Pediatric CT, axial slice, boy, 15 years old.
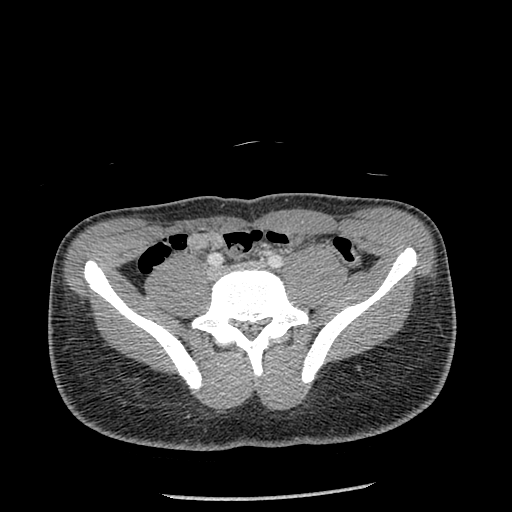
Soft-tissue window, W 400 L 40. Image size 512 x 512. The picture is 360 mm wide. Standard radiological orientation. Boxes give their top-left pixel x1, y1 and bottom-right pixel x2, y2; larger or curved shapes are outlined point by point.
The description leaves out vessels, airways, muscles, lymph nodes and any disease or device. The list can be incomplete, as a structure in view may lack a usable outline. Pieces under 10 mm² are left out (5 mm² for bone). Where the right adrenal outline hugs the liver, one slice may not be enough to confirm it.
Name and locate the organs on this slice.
| Organ or tissue | Where |
|---|---|
| Small intestine | outline [191, 229, 203, 229, 217, 232, 220, 240, 219, 247, 208, 251, 183, 250, 167, 259, 147, 275, 142, 275, 138, 272, 136, 269, 136, 258, 144, 249, 169, 234] |
| Large intestine | x1=222 y1=229 x2=291 y2=260; x1=328 y1=235 x2=360 y2=267 |
| Bones | outline [89, 261, 97, 265, 117, 296, 132, 311, 161, 326, 178, 340, 194, 362, 201, 376, 201, 384, 198, 387, 189, 385, 178, 371, 172, 359, 151, 334, 119, 312, 91, 288, 84, 276, 84, 269]; outline [243, 270, 264, 270, 276, 276, 289, 302, 307, 316, 305, 323, 292, 325, 283, 335, 268, 340, 261, 353, 261, 372, 258, 375, 254, 372, 247, 352, 235, 341, 220, 343, 211, 333, 192, 325, 195, 319, 208, 310, 216, 282, 226, 274] with a hole [265, 317, 270, 317, 271, 321, 252, 341, 228, 322, 231, 318, 254, 321]; outline [407, 248, 412, 249, 415, 253, 416, 261, 414, 266, 336, 336, 313, 378, 310, 381, 304, 381, 302, 379, 304, 361, 322, 329, 345, 308, 359, 304, 373, 295, 387, 277, 396, 259] |
| Skin surface | outline [284, 192, 396, 200, 417, 208, 433, 222, 445, 246, 455, 304, 453, 356, 445, 382, 435, 399, 419, 414, 390, 431, 357, 441, 325, 445, 244, 446, 216, 452, 157, 449, 108, 437, 82, 423, 69, 410, 58, 391, 48, 349, 50, 279, 54, 258, 67, 233, 86, 218, 109, 210, 198, 196, 256, 198] |